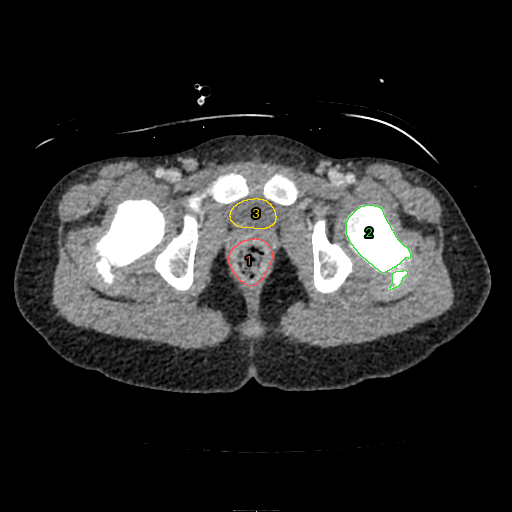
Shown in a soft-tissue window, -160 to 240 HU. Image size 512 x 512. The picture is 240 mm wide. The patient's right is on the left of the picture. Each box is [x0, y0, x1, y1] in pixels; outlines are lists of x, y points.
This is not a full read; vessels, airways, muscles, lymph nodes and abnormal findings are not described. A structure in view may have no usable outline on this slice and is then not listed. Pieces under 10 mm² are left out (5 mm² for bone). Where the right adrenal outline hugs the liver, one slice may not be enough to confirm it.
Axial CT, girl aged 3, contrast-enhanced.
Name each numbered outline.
1: rectum
2: left proximal femur
3: urinary bladder
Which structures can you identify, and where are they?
[{"structure": "right proximal femur", "location": ["[96, 258, 112, 284]", "outline 132,200 148,201 159,210 163,217 163,234 155,246 119,266 111,263 106,255 102,255 98,251 97,244 108,233 118,205 121,202"]},
{"structure": "rectum", "location": ["[228, 238, 272, 285]"]},
{"structure": "urinary bladder", "location": ["[229, 198, 276, 228]"]},
{"structure": "uterus and cervix", "location": ["[234, 229, 264, 239]"]},
{"structure": "left proximal femur", "location": ["outline 364,205 374,205 382,209 395,235 410,252 410,258 406,257 399,264 385,272 379,271 363,258 346,235 348,217 357,208", "[389, 270, 407, 289]"]},
{"structure": "other bones", "location": ["[156, 216, 197, 289]", "[212, 174, 247, 203]", "[264, 176, 296, 204]", "[312, 222, 351, 292]", "[395, 265, 401, 270]"]},
{"structure": "skin surface", "location": ["outline 231,134 275,134 332,156 390,159 431,174 457,204 488,267 489,289 476,317 457,336 400,373 328,390 293,391 251,384 218,393 164,391 118,381 80,367 59,355 26,320 18,306 14,288 16,265 24,239 51,189 73,170 92,162 119,156 178,152"]}]